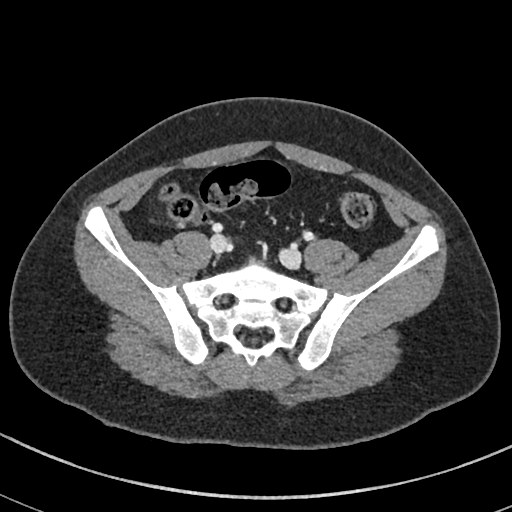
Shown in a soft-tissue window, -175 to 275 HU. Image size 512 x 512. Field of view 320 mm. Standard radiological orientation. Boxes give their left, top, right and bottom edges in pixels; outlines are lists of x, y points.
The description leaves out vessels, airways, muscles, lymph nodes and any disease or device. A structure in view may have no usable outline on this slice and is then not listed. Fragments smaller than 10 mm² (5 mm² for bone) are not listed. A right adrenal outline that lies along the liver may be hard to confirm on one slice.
Transverse CT slice, 10-year-old female, contrast given.
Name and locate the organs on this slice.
- Large intestine: outline (166, 182) (176, 182) (185, 193) (192, 195) (209, 214) (209, 222) (204, 225) (187, 225) (184, 228) (177, 227) (176, 222) (167, 215) (164, 202) (157, 199) (159, 188); outline (257, 158) (271, 158) (288, 167) (293, 180) (286, 192) (274, 197) (249, 199) (222, 211) (214, 211) (204, 204) (197, 187) (208, 171) (224, 164); left=340, top=190, right=376, bottom=228; 24.7 cm²
- Bones: outline (98, 206) (101, 208) (121, 250) (143, 275) (156, 286) (163, 288) (174, 285) (176, 287) (176, 292) (199, 328) (201, 338) (207, 348) (207, 354) (200, 363) (193, 363) (178, 350) (170, 323) (159, 302) (143, 280) (110, 252) (86, 227) (85, 220) (89, 211); outline (253, 264) (324, 289) (327, 294) (323, 303) (308, 314) (309, 321) (297, 333) (292, 347) (277, 347) (268, 356) (260, 355) (250, 365) (243, 354) (235, 353) (228, 343) (216, 341) (211, 336) (209, 325) (198, 315) (198, 308) (190, 303) (182, 286) with a hole (224, 292) (234, 294) (239, 302) (230, 310) (217, 311) (211, 300) with a hole (280, 296) (293, 299) (298, 310) (282, 314) (274, 309) (270, 302) with a hole (238, 323) (252, 327) (268, 325) (276, 336) (258, 350) (245, 348) (232, 334); outline (426, 225) (435, 230) (437, 250) (385, 281) (359, 301) (338, 328) (326, 358) (312, 369) (304, 368) (298, 357) (304, 350) (310, 333) (334, 294) (358, 294) (373, 285) (397, 265)
- Skin surface: outline (252, 96) (316, 102) (371, 122) (405, 148) (458, 207) (491, 276) (501, 327) (493, 369) (468, 397) (400, 431) (344, 449) (304, 451) (215, 443) (167, 443) (126, 433) (99, 422) (47, 394) (22, 370) (14, 355) (9, 332) (12, 283) (28, 244) (63, 194) (86, 172) (165, 118) (201, 104)